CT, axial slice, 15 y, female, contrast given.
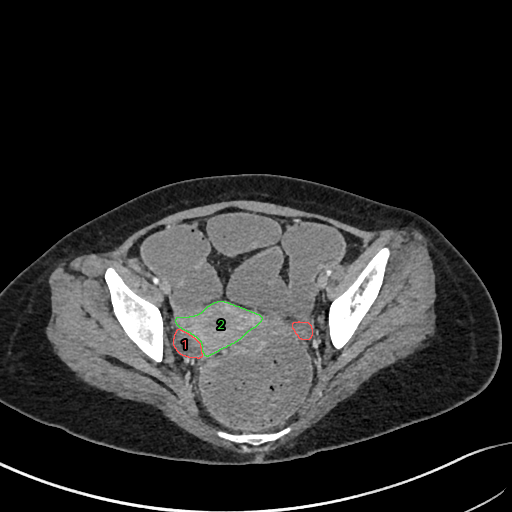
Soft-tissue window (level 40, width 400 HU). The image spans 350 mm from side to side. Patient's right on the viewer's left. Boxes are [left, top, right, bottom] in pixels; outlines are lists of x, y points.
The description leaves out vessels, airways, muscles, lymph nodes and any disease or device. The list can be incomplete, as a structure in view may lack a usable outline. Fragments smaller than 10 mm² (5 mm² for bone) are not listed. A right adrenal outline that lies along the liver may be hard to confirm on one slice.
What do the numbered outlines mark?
1: gonads (ovaries)
2: uterus and cervix
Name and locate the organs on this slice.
- Large intestine: outline 232,212 272,218 284,231 298,222 307,221 331,226 342,234 345,240 343,256 335,266 317,275 317,293 310,318 290,322 294,335 273,329 248,335 262,322 263,313 227,297 215,299 191,315 177,315 172,308 170,286 143,263 140,245 155,231 190,224 206,235 206,223 210,217; 75.7 cm²
- Gonads (ovaries): [173, 329, 202, 358]; [292, 321, 312, 339]; 4.3 cm²
- Uterus and cervix: outline 217,301 224,301 239,306 259,314 262,319 234,343 206,356 202,351 201,342 195,336 179,327 175,319 176,317 196,315; 12.4 cm²
- Rectum: outline 265,332 287,334 304,346 311,362 311,386 299,409 279,425 262,430 236,429 218,420 205,407 199,388 200,369 214,354; 40.9 cm²
- Bones: outline 108,268 112,268 136,295 158,309 163,326 163,346 160,361 156,361 145,353 130,338 116,317 105,278; outline 288,428 289,430 286,433 275,439 264,441 258,445 251,444 248,447 243,446 240,441 228,439 219,435 220,432 233,436 254,434 276,434; outline 383,248 386,248 389,254 378,293 350,338 341,347 337,348 332,342 329,331 330,306 335,299 349,288 374,256
- Skin surface: outline 232,174 272,174 324,184 408,210 433,225 475,271 497,312 501,353 497,369 485,388 449,411 364,441 291,461 254,465 209,465 119,451 81,439 1,404 2,288 64,236 129,200 175,182